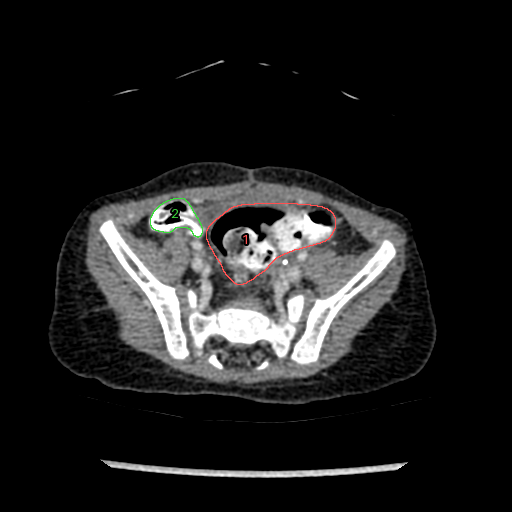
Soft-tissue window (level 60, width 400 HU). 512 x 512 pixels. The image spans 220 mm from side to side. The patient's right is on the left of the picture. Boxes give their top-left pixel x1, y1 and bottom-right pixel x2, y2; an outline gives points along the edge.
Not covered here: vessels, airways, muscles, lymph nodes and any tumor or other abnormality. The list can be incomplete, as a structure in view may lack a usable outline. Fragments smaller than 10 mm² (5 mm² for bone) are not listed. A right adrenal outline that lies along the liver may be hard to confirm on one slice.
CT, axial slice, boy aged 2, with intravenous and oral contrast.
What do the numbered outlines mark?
1: large intestine
2: small intestine
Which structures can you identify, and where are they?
- Small intestine: x1=150 y1=198 x2=202 y2=237
- Large intestine: outline [254, 203, 322, 206, 333, 213, 335, 228, 325, 241, 285, 253, 253, 279, 236, 284, 225, 274, 210, 248, 206, 230, 229, 208]
- Urinary bladder: x1=199 y1=202 x2=226 y2=220
- Bones: outline [108, 220, 111, 220, 124, 242, 148, 271, 164, 285, 174, 288, 179, 303, 181, 330, 188, 351, 184, 358, 175, 358, 168, 350, 162, 325, 149, 298, 120, 263, 100, 231, 101, 226]; x1=188 y1=290 x2=196 y2=308; outline [298, 295, 303, 297, 301, 314, 298, 320, 292, 324, 295, 330, 289, 340, 287, 351, 282, 356, 277, 354, 273, 344, 267, 339, 258, 339, 252, 343, 232, 342, 221, 334, 213, 333, 206, 337, 200, 347, 195, 344, 189, 322, 190, 315, 195, 311, 208, 317, 230, 308, 252, 310, 265, 316, 271, 323, 282, 327, 289, 320, 288, 301]; x1=210 y1=356 x2=221 y2=367; x1=257 y1=363 x2=265 y2=369; outline [386, 241, 395, 250, 393, 257, 370, 282, 338, 310, 326, 330, 317, 358, 308, 363, 299, 363, 293, 359, 294, 347, 306, 330, 308, 316, 316, 300, 324, 300, 340, 290, 365, 266]
- Skin surface: outline [205, 161, 306, 170, 403, 216, 415, 237, 435, 319, 435, 340, 423, 366, 407, 379, 378, 391, 302, 405, 275, 405, 224, 396, 120, 390, 80, 376, 63, 365, 52, 350, 48, 330, 58, 257, 74, 220, 88, 204, 104, 195, 129, 188, 178, 166]